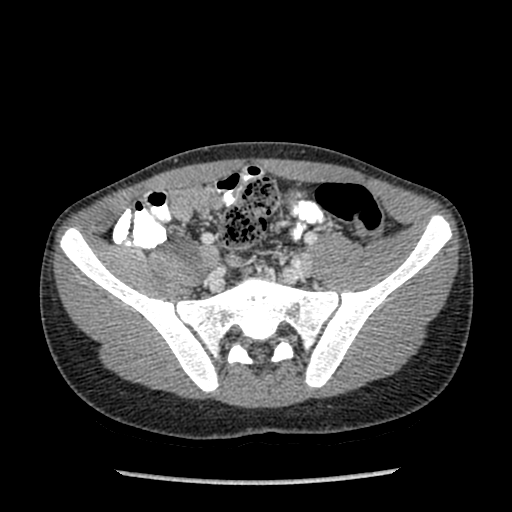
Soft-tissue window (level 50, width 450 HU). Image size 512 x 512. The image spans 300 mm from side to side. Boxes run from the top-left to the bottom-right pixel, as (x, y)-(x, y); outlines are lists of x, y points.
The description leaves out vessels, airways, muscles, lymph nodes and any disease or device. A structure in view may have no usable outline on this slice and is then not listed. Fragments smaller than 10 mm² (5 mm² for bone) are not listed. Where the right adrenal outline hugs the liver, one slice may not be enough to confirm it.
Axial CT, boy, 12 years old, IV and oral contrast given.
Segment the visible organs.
Small intestine at outline (250, 163) (260, 165) (263, 171) (244, 180) (233, 199) (223, 208) (210, 211) (206, 218) (193, 212) (186, 221) (171, 219) (165, 223) (150, 210) (144, 200) (143, 195) (148, 190) (206, 184) (236, 172); (224, 254)-(243, 267); outline (293, 188) (305, 192) (307, 197) (316, 205) (324, 218) (324, 220) (321, 222) (309, 225) (305, 229) (301, 238) (294, 243) (291, 240) (290, 231) (296, 218) (288, 211) (286, 207) (292, 199). Large intestine: (113, 198)-(167, 250); outline (263, 174) (273, 176) (277, 180) (278, 188) (284, 194) (288, 193) (291, 198) (273, 218) (269, 230) (257, 244) (240, 252) (229, 251) (221, 245) (218, 239) (217, 230) (220, 218) (236, 199) (241, 186); outline (318, 182) (357, 182) (368, 187) (374, 194) (383, 214) (384, 226) (382, 233) (377, 237) (361, 237) (354, 232) (351, 223) (343, 223) (324, 213) (312, 197) (313, 189). The skeleton is at outline (434, 216) (446, 221) (450, 237) (425, 265) (391, 291) (367, 317) (335, 370) (319, 387) (306, 382) (306, 371) (327, 325) (326, 320) (308, 347) (296, 328) (286, 320) (282, 320) (273, 333) (263, 339) (246, 335) (234, 324) (217, 341) (215, 354) (187, 324) (216, 374) (217, 386) (205, 391) (186, 373) (152, 324) (86, 275) (60, 245) (64, 234) (74, 228) (114, 277) (137, 292) (174, 305) (185, 300) (209, 298) (249, 279) (266, 280) (309, 292) (334, 292) (339, 296) (344, 292) (367, 290) (394, 272) (409, 257); (228, 345)-(251, 363); (272, 342)-(292, 361). The outer skin contour is at outline (250, 141) (294, 142) (341, 152) (437, 192) (459, 213) (471, 251) (471, 324) (455, 373) (444, 389) (422, 408) (387, 423) (341, 433) (261, 434) (223, 440) (189, 440) (147, 432) (102, 415) (82, 400) (59, 372) (44, 336) (39, 296) (44, 250) (58, 217) (85, 196) (174, 154) (213, 144).